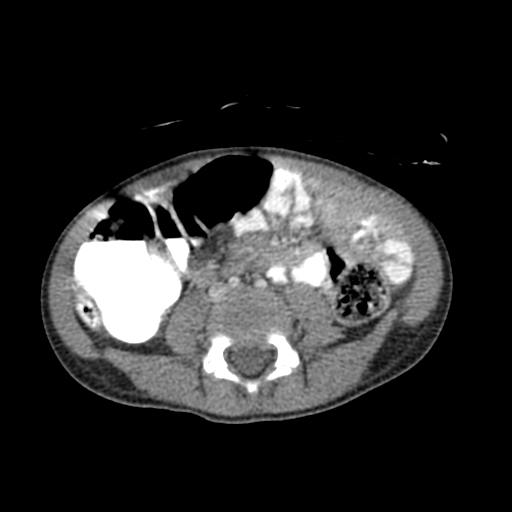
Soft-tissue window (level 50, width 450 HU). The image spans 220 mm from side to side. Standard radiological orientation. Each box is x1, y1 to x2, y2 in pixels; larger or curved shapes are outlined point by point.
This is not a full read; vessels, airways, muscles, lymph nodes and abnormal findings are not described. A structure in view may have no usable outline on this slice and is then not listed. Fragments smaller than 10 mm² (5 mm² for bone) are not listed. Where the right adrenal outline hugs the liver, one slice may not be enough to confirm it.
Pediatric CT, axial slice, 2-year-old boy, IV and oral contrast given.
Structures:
The large bowel is at outline [232, 153, 265, 156, 272, 160, 274, 174, 269, 187, 254, 209, 235, 215, 214, 228, 187, 256, 179, 296, 161, 312, 152, 336, 140, 342, 124, 342, 110, 334, 96, 332, 82, 322, 70, 289, 74, 265, 85, 239, 112, 199, 131, 198, 147, 203, 168, 201, 176, 185, 191, 171, 215, 156]; outline [362, 261, 374, 262, 379, 267, 387, 281, 390, 300, 383, 312, 373, 321, 358, 327, 343, 325, 335, 319, 333, 314, 332, 301, 334, 294, 346, 271, 353, 264]; area 40.4 cm². Small bowel at x1=133 y1=179 x2=176 y2=201; outline [279, 167, 346, 186, 386, 211, 405, 230, 413, 244, 415, 267, 407, 283, 396, 287, 376, 260, 361, 258, 345, 267, 330, 301, 315, 284, 295, 280, 278, 288, 260, 272, 233, 273, 208, 286, 185, 290, 190, 257, 216, 230, 235, 218, 251, 214, 264, 202]; area 32.4 cm². The bone is at outline [218, 335, 222, 335, 229, 338, 230, 344, 223, 350, 222, 354, 227, 365, 227, 369, 237, 377, 238, 381, 226, 378, 217, 378, 212, 372, 208, 373, 204, 369, 204, 358, 212, 345, 212, 339]; x1=247 y1=381 x2=258 y2=391; outline [272, 333, 279, 333, 284, 336, 290, 347, 297, 354, 298, 364, 295, 367, 293, 367, 287, 375, 281, 375, 272, 379, 267, 379, 267, 377, 276, 369, 275, 363, 278, 355, 277, 348, 268, 341, 268, 336]. Body surface (skin) at outline [234, 145, 274, 145, 275, 148, 324, 156, 379, 180, 414, 203, 439, 232, 451, 265, 451, 300, 437, 338, 418, 362, 397, 377, 337, 407, 292, 419, 223, 423, 186, 413, 127, 405, 94, 393, 65, 369, 44, 328, 41, 284, 54, 244, 77, 214, 134, 174, 190, 150].